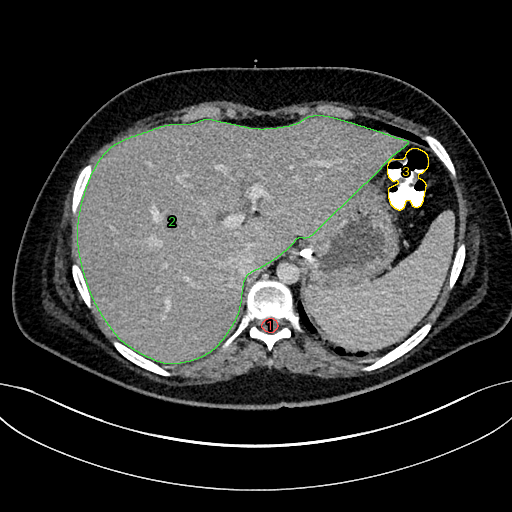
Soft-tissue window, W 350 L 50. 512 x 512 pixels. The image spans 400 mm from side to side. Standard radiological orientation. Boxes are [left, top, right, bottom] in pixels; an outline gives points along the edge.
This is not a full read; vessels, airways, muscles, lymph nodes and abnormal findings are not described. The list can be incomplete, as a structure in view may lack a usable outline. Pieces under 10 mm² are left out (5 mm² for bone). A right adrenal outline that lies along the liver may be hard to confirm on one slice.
CT, axial slice, 15 y, male, with contrast.
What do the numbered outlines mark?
1: vertebral canal
2: liver
3: large bowel
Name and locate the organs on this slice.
- Vertebral canal: [261, 318, 278, 332]
- Left lung: [302, 312, 308, 324]; outline 390,127 405,131 413,135 416,139 414,140 392,133 389,131
- Esophagus: [297, 243, 316, 264]
- Liver: outline 313,115 351,122 408,143 312,235 297,238 276,258 246,276 235,321 210,352 190,361 163,363 121,341 94,303 77,245 82,197 102,155 126,138 169,124 212,119 263,129 288,126
- Spleen: outline 447,210 454,217 452,251 439,292 427,312 402,338 384,347 356,350 333,342 312,315 306,303 305,289 310,285 357,286 380,278 422,243 435,219
- Stomach: outline 370,183 380,187 387,202 398,240 395,257 384,271 362,283 329,285 312,282 309,267 317,260 318,249 311,240
- Large bowel: [387, 148, 428, 210]
- Bone: outline 88,166 90,168 90,174 83,189 80,200 74,210 72,206 76,182 81,172; outline 74,266 77,266 79,268 83,277 89,294 89,305 81,296 74,281 72,273 72,268; outline 115,343 121,344 143,358 149,360 165,371 168,375 156,373 129,360 116,348; outline 264,281 278,282 289,291 291,296 290,310 297,318 298,328 285,317 277,318 270,315 258,318 254,316 247,321 241,331 226,345 226,342 237,331 242,321 249,313 248,294 250,290 256,283; outline 253,327 260,332 270,335 273,335 284,328 287,328 290,332 290,335 289,337 278,339 274,342 271,349 268,349 267,344 263,340 254,338 250,335 250,330; outline 428,324 429,329 427,333 420,341 405,353 384,365 370,370 365,369 395,349; outline 428,137 437,141 444,149 453,166 453,173 431,147 427,139; outline 461,246 463,246 465,254 463,263 454,283 450,286 450,276 452,267 454,264 456,254
- Body surface (skin): outline 250,66 265,69 336,66 370,70 402,80 438,103 477,150 510,215 510,322 491,337 382,389 334,403 297,409 214,409 164,401 85,371 28,339 18,326 12,306 16,257 34,203 76,133 109,100 148,78 181,70